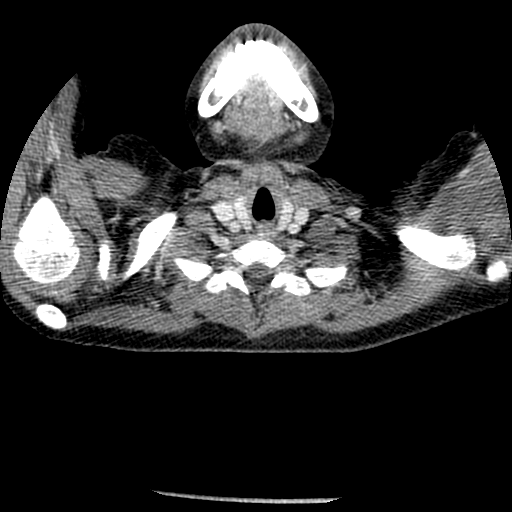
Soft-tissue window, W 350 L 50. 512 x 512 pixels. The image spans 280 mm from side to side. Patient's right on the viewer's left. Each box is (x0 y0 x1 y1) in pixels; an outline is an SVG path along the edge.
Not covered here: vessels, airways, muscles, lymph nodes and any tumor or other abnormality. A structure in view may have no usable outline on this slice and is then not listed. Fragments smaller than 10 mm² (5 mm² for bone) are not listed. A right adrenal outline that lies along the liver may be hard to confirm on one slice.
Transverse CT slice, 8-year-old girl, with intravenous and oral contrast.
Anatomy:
| Label | Position |
|---|---|
| Vertebral canal | outline M255 264L264 265L271 272L269 279L261 285L251 284L246 277V272L248 269Z |
| Esophagus | (253 220 274 233) |
| Bone | outline M42 199H47L53 204L60 219L71 233L74 241L72 245L77 248L79 254L71 271L56 281L40 282L33 279L26 274L14 256V248L20 241L19 231L33 207Z; outline M45 304L57 308L65 317V324L63 326L54 327L44 322L38 316L36 311L38 307Z; (98 246 109 279); outline M166 214H170L174 218V222L170 230L171 233L165 236L168 239L164 238L150 258L136 271L132 273H127L135 259L140 243L139 238L142 230L149 223Z; outline M178 259L205 264L209 266L210 271L204 277L197 280H192L184 274L177 263Z; outline M249 40H262L285 49L283 52L295 70L300 72L298 75L301 81L314 99L317 117L313 121H305L296 115L274 92L271 93L269 87L266 89L264 80L253 78L246 81V89L239 90L214 114H200V96L215 75L225 52H232L238 43L244 44Z; outline M227 269L232 271L237 269V272L241 277L247 292L231 285L228 280L225 283V288L217 292L210 291L207 288L206 284L214 274H220Z; outline M251 240H264L269 242L273 244L285 256L273 267H270L264 262L258 260H255L248 265H244L234 257L232 252L234 250H238Z; outline M284 271L299 278H303L309 287V292L298 295L287 291V286L285 283L278 287L272 285L271 282L274 277L280 272Z; outline M338 267L344 268V274L343 277L332 285H316L307 275V270L309 269H334Z; outline M405 226L427 230L438 236H455L459 234L462 239H471L474 244L473 250L475 254L466 265L457 269L431 264L405 245L400 234Z; (488 261 506 279) |
| Body surface (skin) | outline M247 24H264L280 31L316 67L331 93L334 109L331 134L321 156L320 168L329 177L364 196L376 198L383 195L411 176L461 132L471 131L482 139L510 211V295L504 301L490 309L383 345L333 353L138 352L79 345L46 337L11 311L1 297V210L22 151L58 93L75 78L85 82L87 106L80 140L86 149L95 150L117 136L132 134L147 140L173 162L191 165L198 159V150L185 115L188 87L216 45L232 31Z |